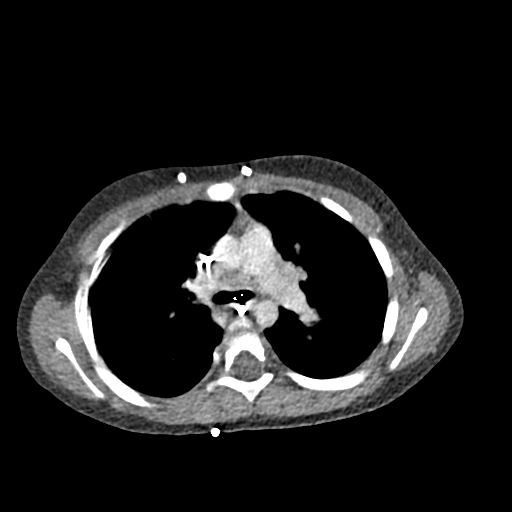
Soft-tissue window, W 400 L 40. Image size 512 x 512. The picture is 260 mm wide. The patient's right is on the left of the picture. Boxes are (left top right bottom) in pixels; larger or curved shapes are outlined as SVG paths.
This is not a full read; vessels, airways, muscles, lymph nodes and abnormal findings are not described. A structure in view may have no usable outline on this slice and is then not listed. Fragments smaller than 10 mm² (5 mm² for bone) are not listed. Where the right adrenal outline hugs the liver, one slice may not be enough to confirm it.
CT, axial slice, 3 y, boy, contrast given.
Structures:
Right lung: outline M194 201L226 202L233 207V216L226 231L196 256L194 272L183 283L194 300L209 309L212 320L222 330V336L213 350L208 370L195 385L170 397L149 395L125 383L102 357L94 337L90 291L116 241L132 224L167 206Z
Thymus: outline M234 198L238 199L241 206L251 220L240 235H235L229 232V228L237 214L236 207L232 201Z
Vertebral canal: (230 351 263 381)
Esophagus: (230 302 253 318)
Left lung: outline M279 192L304 196L351 225L365 239L383 273L386 302L381 335L357 365L333 377H311L293 369L279 357L266 336L267 330L279 325L283 309L295 315L308 340L322 320L302 288V284L308 281V271L283 256L274 242L272 231L250 210L251 196Z with a hole M296 241L301 244L299 255L292 248Z
Bone: outline M59 338L64 339L69 344L71 352L79 368L101 392V397L97 396L93 392L84 381L80 373L69 358L56 347V341Z; outline M120 227L121 228L116 236L103 251L101 259L97 266L98 272L87 286L86 311L91 322L93 342L98 358V360L96 361L91 356L80 333L78 323L76 320L75 301L78 291L80 289V294L82 296L84 295V292L86 290L85 282L90 278L92 274L94 265L98 259L95 256L102 241Z; outline M97 366L103 367L122 383L133 390L149 405H137L126 401L120 397L101 378L96 369Z; (208 183 233 199); outline M266 373L272 375L271 379L258 391L253 397V399L250 401L241 391H238L227 385L217 383L220 378L225 376H229L240 381L253 382Z; outline M245 334H254L258 338L263 348L264 359L262 361L258 359L249 350L242 349L234 356L227 370L225 366L226 352L229 349L231 342L235 338Z; outline M361 372L364 375L358 383L345 389L336 390L311 389L301 385L289 375L291 373H294L311 379L327 380L341 378L356 373L358 374Z; (322 198 351 220); outline M370 238H375L380 241L387 251L392 267L391 275L388 276L384 271L370 243Z; (383 300 398 342); outline M421 308H424L427 312L426 319L413 335L411 341L398 363L392 368L390 366L395 357L402 349L412 328L416 316Z
Body surface (skin): outline M286 155L327 158L368 177L390 198L451 277L462 304L461 328L449 350L424 377L391 402L344 419L292 428L182 435L140 433L103 423L66 405L33 378L18 345L20 302L37 270L90 198L113 181L141 170L225 164Z